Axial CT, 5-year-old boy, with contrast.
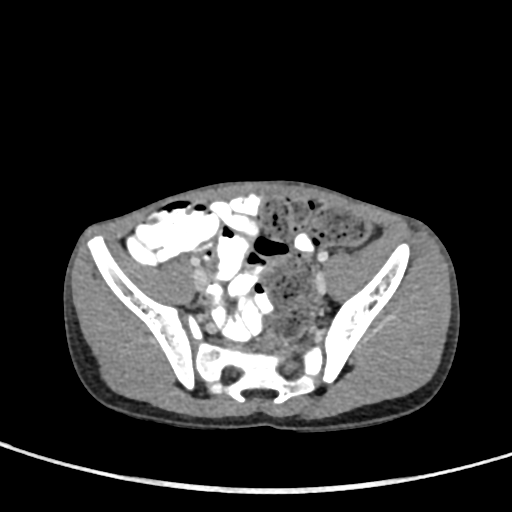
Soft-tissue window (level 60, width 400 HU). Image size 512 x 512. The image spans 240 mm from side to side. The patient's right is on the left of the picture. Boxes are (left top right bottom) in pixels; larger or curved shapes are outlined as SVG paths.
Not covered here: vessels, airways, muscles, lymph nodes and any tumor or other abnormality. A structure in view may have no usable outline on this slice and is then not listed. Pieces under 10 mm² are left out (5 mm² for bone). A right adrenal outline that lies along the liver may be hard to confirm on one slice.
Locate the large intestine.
Outline M274 193L303 194L339 202L367 217L373 224V230L368 240L358 247L332 245L318 251L314 259V286L319 306L313 323L298 342L267 351L258 348L256 342L264 326V317L274 309L265 286L258 278L268 260L251 244L260 232L256 220L260 202L264 196Z.
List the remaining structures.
Small intestine: outline M253 191L264 193L254 213L258 231L249 246L267 261L256 276L272 308L262 317V329L255 338L237 342L218 331L208 312L204 292L209 275L206 262L200 255L184 251L160 264L143 265L129 253L125 237L135 224L166 202L177 199L227 202Z; (293 232 315 253)
Bones: outline M96 236L102 237L118 267L141 292L155 302L176 310L191 352L193 369L191 388L186 387L178 379L151 330L114 293L104 279L88 246V242Z; (188 316 201 339); outline M203 343L246 354L275 357L278 360L275 371L287 382H296L307 374L305 356L317 347L321 352V365L316 374L306 375L313 381V388L310 391L275 403L274 400L279 395L276 389L264 386L248 387L239 392L244 399L240 402L225 389L236 383L244 375V370L233 364H227L220 370L217 380H206L196 367L198 349Z; outline M401 244L407 245L409 255L398 286L370 322L335 378L331 382L324 381L327 359L325 340L334 318L344 303L372 280Z
Skin surface: outline M247 180L299 181L335 190L409 216L428 227L440 240L455 273L459 330L449 371L437 392L421 408L385 423L336 431L294 433L268 428L219 431L177 427L123 415L101 404L86 389L68 349L63 306L66 269L81 235L98 222L196 188Z